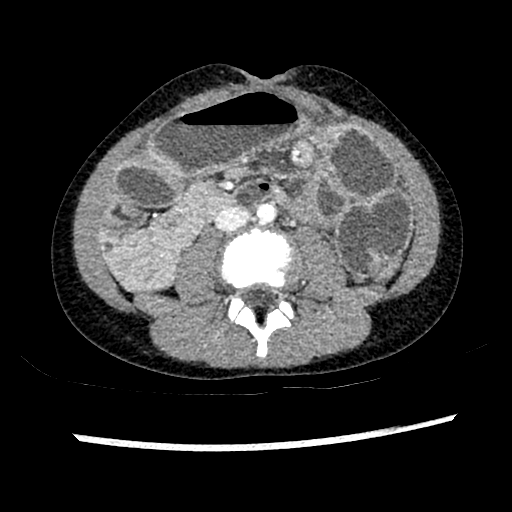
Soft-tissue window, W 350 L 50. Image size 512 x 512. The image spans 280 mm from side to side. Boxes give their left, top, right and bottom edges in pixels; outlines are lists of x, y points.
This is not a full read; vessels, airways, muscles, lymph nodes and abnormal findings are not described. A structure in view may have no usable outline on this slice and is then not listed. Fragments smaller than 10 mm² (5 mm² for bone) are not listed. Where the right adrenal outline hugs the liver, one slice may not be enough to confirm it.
CT, axial slice, 9 y, female, with intravenous contrast.
On this slice:
Small intestine at outline (257, 89) (281, 94) (296, 104) (313, 126) (343, 122) (358, 124) (387, 149) (395, 162) (399, 187) (413, 205) (414, 226) (407, 247) (399, 256) (387, 259) (372, 278) (357, 279) (341, 266) (332, 235) (325, 227) (301, 221) (277, 203) (267, 201) (252, 211) (229, 207) (213, 218) (181, 253) (173, 281) (166, 289) (125, 290) (106, 263) (98, 235) (139, 232) (166, 208) (143, 207) (124, 197) (112, 184) (114, 168) (172, 116). Large intestine at left=98, top=201, right=148, bottom=232; outline (402, 257) (403, 260) (399, 269) (390, 279) (384, 281) (377, 281) (374, 279) (388, 261) (394, 261). Skeleton: outline (255, 228) (262, 232) (268, 230) (270, 233) (282, 236) (290, 248) (288, 255) (290, 259) (286, 265) (278, 269) (283, 272) (284, 280) (280, 286) (273, 286) (262, 281) (236, 287) (222, 274) (226, 247) (239, 235) (249, 234); outline (233, 298) (239, 298) (243, 302) (242, 306) (250, 309) (254, 316) (256, 325) (261, 329) (266, 326) (267, 315) (275, 309) (278, 309) (282, 301) (289, 304) (293, 313) (293, 316) (288, 319) (290, 324) (289, 326) (276, 328) (268, 336) (266, 342) (267, 352) (264, 356) (259, 356) (256, 354) (258, 341) (253, 334) (245, 326) (236, 323) (229, 317) (228, 311). The outer skin contour is at outline (210, 64) (234, 66) (259, 77) (273, 76) (303, 65) (325, 66) (343, 72) (379, 98) (433, 157) (453, 191) (461, 219) (463, 245) (453, 296) (438, 321) (420, 338) (382, 359) (332, 373) (200, 380) (167, 375) (123, 361) (90, 342) (71, 323) (58, 299) (51, 265) (54, 223) (67, 188) (91, 152) (147, 96) (171, 79).